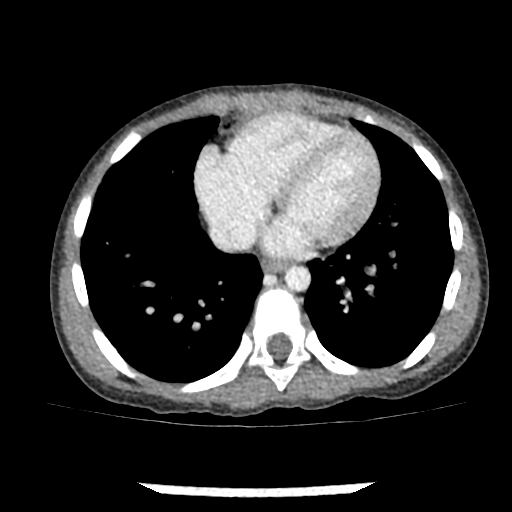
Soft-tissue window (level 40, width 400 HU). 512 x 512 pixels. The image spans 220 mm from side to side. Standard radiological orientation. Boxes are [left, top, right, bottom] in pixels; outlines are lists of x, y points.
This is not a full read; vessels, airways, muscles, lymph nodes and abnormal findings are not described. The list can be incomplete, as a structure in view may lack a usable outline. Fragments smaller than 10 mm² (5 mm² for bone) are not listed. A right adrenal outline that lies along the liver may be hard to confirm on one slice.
Axial CT, 5-year-old female, IV contrast given.
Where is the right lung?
Outline 213,116 218,118 217,126 201,146 191,174 195,217 215,249 224,254 245,254 255,258 261,271 261,284 239,342 227,361 192,381 165,381 128,362 99,324 90,305 82,268 82,239 98,188 115,164 144,139 166,126 with a hole 143,279 152,279 157,285 154,288 131,287 with a hole 177,311 181,311 184,318 179,324 174,324 171,317 with a hole 194,319 202,323 202,328 195,334 189,331; 54.5 cm².
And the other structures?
Spinal canal: [267, 333, 290, 359]
Left lung: outline 356,122 380,128 397,137 417,155 437,181 447,210 447,229 453,253 441,304 431,326 404,357 387,365 358,365 329,351 322,344 305,303 312,283 310,263 317,261 312,264 332,268 335,265 330,257 356,236 378,204 382,165 374,144 355,125 with a hole 389,249 398,251 395,258 400,266 398,271 388,268 385,263 with a hole 372,261 380,273 377,280 372,280 361,270 365,263 with a hole 340,273 348,277 346,281 354,295 355,302 347,319 337,302 341,291 333,283 with a hole 370,282 376,286 378,297 375,300 363,291; 36.4 cm²
Heart: outline 269,112 306,114 349,126 368,140 377,156 380,183 371,213 352,237 319,257 289,259 257,252 224,251 213,241 202,216 194,183 200,154 214,139 255,116; 40.8 cm²
Esophagus: [261, 257, 290, 274]
Left nipple region: [387, 113, 411, 131]
Bones: [72, 264, 87, 305]; [74, 196, 90, 236]; outline 95,329 101,332 115,349 127,368 134,374 132,377 117,369 102,353 93,335 93,331; [110, 133, 140, 162]; outline 244,334 249,338 251,342 251,350 244,359 236,375 231,380 205,390 193,392 182,390 188,384 205,378 226,365 240,347 242,337; outline 271,289 285,290 291,295 297,305 299,322 305,331 305,339 313,331 320,344 330,354 357,371 353,374 333,372 304,345 303,349 309,358 301,361 280,390 260,364 250,364 255,347 253,330 258,302 260,297 with a hole 279,331 289,335 293,342 287,360 292,365 283,369 274,369 269,367 273,362 266,351 265,344 269,335; [404, 333, 434, 367]; [414, 145, 442, 178]; [444, 270, 460, 309]; [449, 212, 462, 249]
Skin surface: outline 272,83 316,85 362,96 414,123 443,151 469,197 487,259 487,308 473,349 453,372 415,394 395,399 355,399 323,409 282,409 248,417 173,415 129,407 101,397 81,380 68,362 58,341 51,312 50,268 54,241 62,211 76,180 111,136 160,104 215,86